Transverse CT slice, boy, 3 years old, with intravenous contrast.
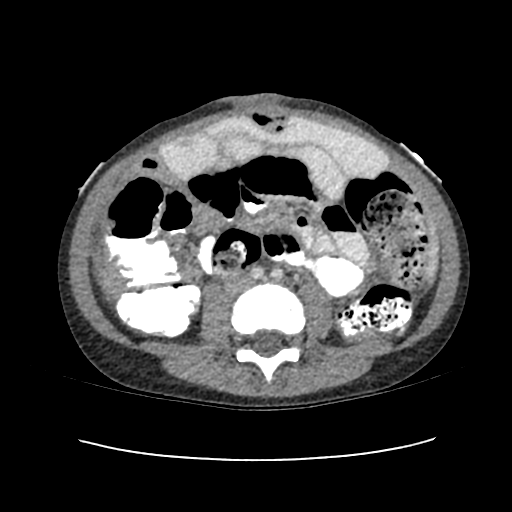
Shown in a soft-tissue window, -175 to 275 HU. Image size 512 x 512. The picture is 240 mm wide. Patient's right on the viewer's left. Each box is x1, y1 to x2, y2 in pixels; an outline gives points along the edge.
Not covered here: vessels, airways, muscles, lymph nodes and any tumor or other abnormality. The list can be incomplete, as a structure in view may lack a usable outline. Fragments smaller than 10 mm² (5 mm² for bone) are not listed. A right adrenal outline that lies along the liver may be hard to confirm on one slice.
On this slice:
Large bowel at outline [140, 174, 153, 176, 161, 184, 164, 200, 157, 229, 183, 272, 199, 285, 202, 292, 201, 305, 194, 319, 184, 333, 174, 338, 137, 335, 122, 324, 115, 311, 121, 284, 102, 250, 100, 221, 104, 208, 127, 178]; x1=211 y1=225 x2=262 y2=278; outline [387, 167, 397, 170, 410, 182, 425, 206, 438, 243, 437, 274, 403, 328, 346, 344, 341, 341, 334, 324, 334, 308, 340, 300, 371, 280, 375, 262, 368, 240, 345, 209, 342, 193, 349, 178, 372, 178]. The small bowel is at outline [253, 109, 282, 111, 350, 130, 371, 140, 389, 155, 389, 163, 373, 175, 351, 174, 341, 187, 341, 205, 365, 238, 373, 262, 369, 279, 341, 298, 330, 295, 306, 268, 268, 261, 262, 236, 239, 223, 223, 225, 213, 237, 209, 249, 211, 276, 205, 281, 191, 277, 158, 226, 166, 198, 164, 185, 151, 173, 131, 170, 143, 155, 167, 140, 226, 116]. Bone: outline [267, 283, 286, 288, 301, 304, 305, 322, 297, 333, 288, 334, 275, 328, 261, 328, 253, 333, 240, 333, 232, 325, 233, 307, 238, 298, 247, 290]; outline [288, 348, 296, 348, 299, 351, 297, 360, 282, 361, 272, 372, 271, 378, 269, 380, 266, 378, 261, 368, 255, 362, 239, 361, 236, 357, 236, 353, 240, 349, 250, 349, 262, 357, 269, 358, 274, 356, 281, 350]. Body surface (skin) at outline [257, 93, 318, 100, 361, 118, 413, 151, 440, 181, 457, 211, 469, 259, 468, 286, 459, 319, 445, 344, 427, 364, 380, 393, 313, 407, 277, 410, 236, 410, 186, 403, 132, 389, 110, 379, 87, 358, 68, 325, 58, 284, 59, 247, 74, 202, 91, 173, 126, 144, 160, 122, 220, 98].